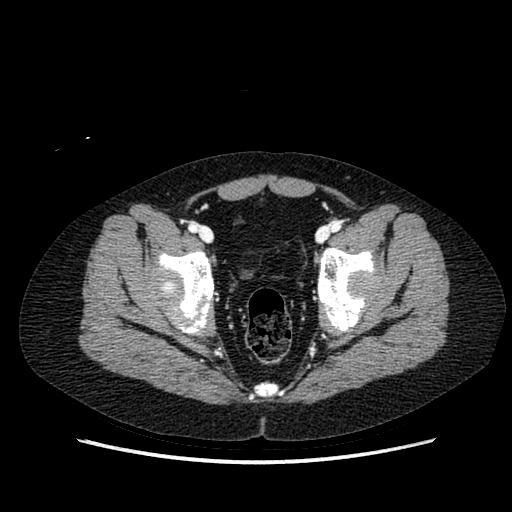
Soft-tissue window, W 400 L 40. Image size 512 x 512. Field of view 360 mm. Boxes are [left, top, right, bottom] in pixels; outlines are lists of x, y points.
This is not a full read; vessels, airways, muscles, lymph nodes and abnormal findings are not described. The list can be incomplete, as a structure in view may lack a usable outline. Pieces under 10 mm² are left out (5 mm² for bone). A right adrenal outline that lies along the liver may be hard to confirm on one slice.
CT, axial slice, 13 y, male, IV and oral contrast given.
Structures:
| Label | Position |
|---|---|
| Rectum | outline 261,286 270,286 281,294 292,326 289,351 280,360 269,364 261,363 245,341 248,325 248,297 |
| Bone | outline 194,252 202,252 207,259 213,282 213,292 209,298 204,294 200,297 196,304 196,313 191,318 186,316 180,308 180,304 185,296 184,280 181,274 174,269 164,266 160,258 163,254 169,256 184,256; outline 206,305 208,306 208,308 204,314 205,323 202,326 199,326 193,332 186,331 186,329 194,325 195,321 201,318 202,309; outline 261,384 273,384 281,393 267,392 263,395 256,395 253,400 250,400 248,397 254,392 255,388; outline 329,248 335,248 348,254 368,252 372,265 370,270 358,269 352,271 347,277 347,293 352,299 361,300 363,305 359,310 356,322 345,330 332,323 329,317 332,310 320,299 318,294 321,259 |
| Body surface (skin) | outline 250,150 315,154 353,164 404,188 456,221 483,251 503,291 503,318 484,366 451,391 408,415 351,435 303,443 278,443 265,439 217,443 157,435 106,417 40,378 24,357 18,323 30,278 57,236 87,210 161,172 209,156 |